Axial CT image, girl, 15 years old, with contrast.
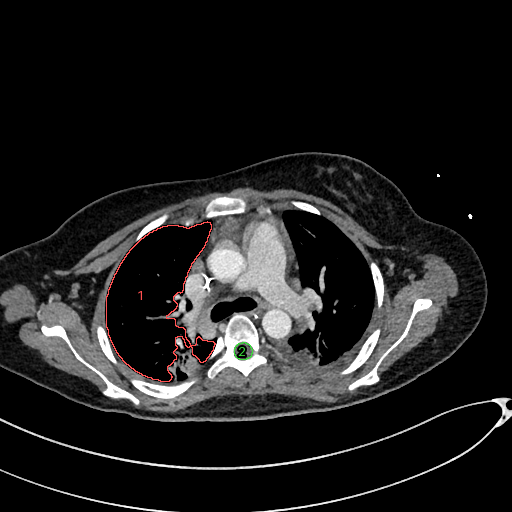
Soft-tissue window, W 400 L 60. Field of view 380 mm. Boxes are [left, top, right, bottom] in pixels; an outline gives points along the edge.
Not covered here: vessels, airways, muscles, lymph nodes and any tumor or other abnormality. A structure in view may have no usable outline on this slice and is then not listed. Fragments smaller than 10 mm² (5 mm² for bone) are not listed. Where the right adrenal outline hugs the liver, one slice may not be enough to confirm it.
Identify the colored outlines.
1: right lung
2: spinal canal
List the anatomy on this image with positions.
The right lung is at outline 207,221 211,224 207,241 191,264 182,292 173,297 176,308 166,317 174,318 175,324 185,329 191,345 199,336 213,341 213,350 205,361 200,362 192,354 192,348 178,336 175,338 177,348 173,352 176,359 167,367 171,379 152,379 126,364 110,340 106,327 108,289 126,254 149,232 167,225 188,228. The thymus is at [210, 216, 240, 243]. The spinal canal is at [234, 342, 252, 359]. Esophagus at [249, 310, 262, 323]. Left lung: outline 289,210 308,212 329,221 359,251 371,274 373,306 369,321 360,337 330,361 322,361 319,332 313,351 306,345 296,349 290,342 294,337 316,329 315,316 324,309 322,296 326,289 326,266 319,270 318,290 302,284 298,257 283,217. Left breast at outline 327,163 353,166 372,178 385,191 395,206 399,217 396,229 387,231 369,223 324,190 317,182 315,172 319,166. The bones are at outline 44,325 49,328 55,325 61,326 65,331 70,345 76,353 87,364 100,372 115,386 136,398 138,400 138,403 135,403 128,397 112,397 106,395 104,392 107,389 107,384 103,379 95,371 75,356 70,346 63,338 59,336 46,336 41,330 42,326; outline 99,327 101,327 105,332 115,362 110,360 101,348 97,335 97,330; outline 133,380 139,380 163,386 178,386 184,383 193,382 187,389 172,398 158,398 144,393 138,389 133,384; outline 164,216 164,220 159,225 150,229 138,238 140,232 147,225; [207, 197, 244, 217]; outline 238,314 244,315 255,328 259,347 256,351 246,341 239,341 234,346 233,355 238,360 247,360 257,354 263,356 266,361 265,363 256,366 246,376 238,369 226,366 217,372 212,370 210,374 212,377 210,377 208,376 208,371 225,354 227,349 224,345 216,354 212,355 218,339 220,337 222,339 225,337 226,327 231,319; [294, 202, 319, 213]; outline 376,330 379,330 378,338 367,359 354,370 348,373 343,373 357,357 367,339; outline 417,299 429,299 432,303 428,308 419,310 414,315 406,335 382,358 376,370 378,380 370,384 361,384 352,389 349,389 349,386 351,384 368,374 376,366 381,357 400,338 412,315 413,306; outline 372,264 374,264 379,270 383,282 383,298 380,305 378,305 378,296 371,268. Skin surface: outline 304,152 340,154 367,164 391,181 420,216 459,234 477,255 487,287 483,313 466,340 441,363 412,382 363,403 333,411 287,414 250,421 152,421 108,413 75,403 0,367 1,254 48,236 86,205 124,188 209,178 278,156.